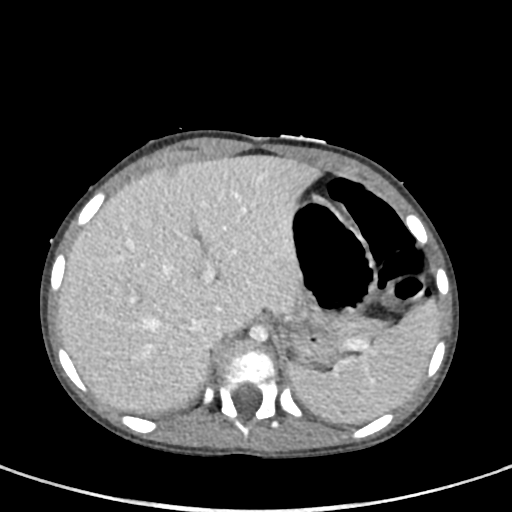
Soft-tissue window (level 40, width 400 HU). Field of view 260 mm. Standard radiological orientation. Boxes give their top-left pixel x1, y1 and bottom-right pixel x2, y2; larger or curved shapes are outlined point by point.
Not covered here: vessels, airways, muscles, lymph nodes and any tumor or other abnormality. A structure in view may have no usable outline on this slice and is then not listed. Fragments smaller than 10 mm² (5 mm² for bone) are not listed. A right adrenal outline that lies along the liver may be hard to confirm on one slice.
Pediatric CT, axial slice, 6-year-old female, with contrast.
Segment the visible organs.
The liver is at outline [254, 155, 294, 160, 321, 170, 295, 201, 288, 221, 288, 236, 301, 290, 298, 309, 289, 314, 279, 314, 266, 307, 248, 324, 222, 334, 209, 350, 207, 374, 200, 393, 186, 405, 155, 413, 127, 412, 107, 405, 84, 381, 66, 348, 60, 329, 62, 284, 70, 253, 78, 238, 114, 194, 143, 176, 183, 164]. Spinal canal: x1=233 y1=386 x2=260 y2=414. Spleen at outline [424, 299, 432, 299, 436, 303, 438, 333, 425, 371, 407, 399, 392, 410, 361, 423, 331, 421, 305, 406, 288, 379, 288, 362, 315, 371, 329, 371, 344, 360, 363, 356, 414, 304]. Stomach at outline [307, 201, 328, 205, 348, 223, 367, 249, 375, 270, 375, 287, 370, 299, 337, 328, 337, 356, 326, 366, 299, 359, 286, 341, 287, 330, 302, 325, 308, 315, 290, 231, 293, 211]. Large intestine: outline [333, 173, 364, 182, 393, 206, 417, 240, 426, 263, 425, 276, 431, 295, 421, 297, 400, 310, 390, 309, 381, 302, 377, 293, 376, 265, 368, 246, 348, 215, 326, 193, 326, 179]. Pancreas: x1=337 y1=318 x2=384 y2=347. Skeleton: x1=52 y1=257 x2=64 y2=288; x1=60 y1=351 x2=83 y2=387; x1=79 y1=195 x2=103 y2=223; x1=124 y1=416 x2=154 y2=432; x1=221 y1=388 x2=235 y2=416; outline [250, 352, 265, 355, 269, 359, 273, 370, 271, 374, 265, 377, 262, 381, 266, 384, 272, 383, 276, 388, 273, 413, 268, 417, 259, 418, 256, 415, 263, 400, 263, 393, 257, 383, 249, 380, 243, 380, 233, 384, 230, 381, 230, 377, 234, 372, 235, 360]; x1=280 y1=390 x2=299 y2=415; x1=356 y1=415 x2=390 y2=437; x1=407 y1=216 x2=426 y2=241; x1=429 y1=344 x2=443 y2=373; x1=437 y1=270 x2=447 y2=292. Outer skin contour at outline [192, 130, 223, 130, 257, 136, 298, 135, 353, 151, 393, 175, 430, 220, 447, 252, 455, 277, 459, 311, 457, 339, 449, 368, 436, 393, 420, 414, 392, 438, 363, 449, 312, 457, 209, 457, 172, 453, 138, 445, 112, 433, 85, 413, 60, 383, 46, 351, 40, 322, 42, 272, 57, 229, 80, 197, 127, 155, 157, 138].